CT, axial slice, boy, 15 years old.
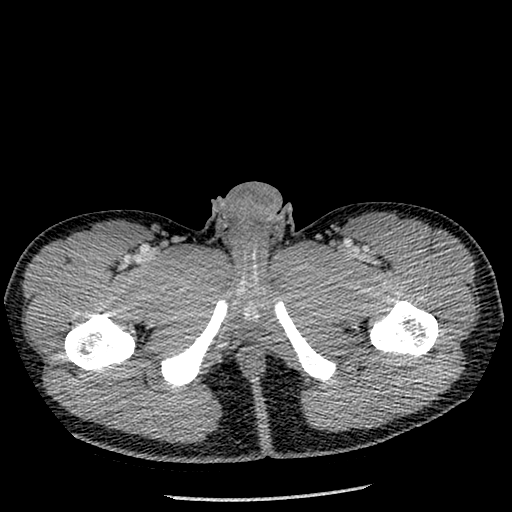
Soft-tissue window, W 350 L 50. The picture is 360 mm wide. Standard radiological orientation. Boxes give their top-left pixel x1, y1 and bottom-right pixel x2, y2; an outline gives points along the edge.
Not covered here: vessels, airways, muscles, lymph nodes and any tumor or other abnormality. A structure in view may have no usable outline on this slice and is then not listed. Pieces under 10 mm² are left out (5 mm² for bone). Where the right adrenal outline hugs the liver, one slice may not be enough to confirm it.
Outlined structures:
Right proximal femur at outline [97, 315, 106, 317, 121, 331, 127, 333, 133, 340, 133, 350, 124, 359, 95, 368, 84, 368, 69, 357, 65, 348, 65, 340, 71, 331]; about 12.9 cm² on this slice. The left proximal femur is at outline [403, 301, 430, 314, 436, 321, 436, 337, 424, 353, 415, 354, 398, 350, 381, 350, 372, 343, 370, 334, 374, 325, 381, 322, 397, 303]; about 12.6 cm² on this slice. Other bones: outline [220, 301, 222, 301, 226, 306, 225, 315, 203, 355, 197, 374, 193, 379, 182, 385, 174, 385, 170, 383, 162, 373, 162, 362, 167, 358, 182, 353, 193, 344, 206, 328, 217, 303]; outline [279, 302, 283, 304, 296, 329, 309, 346, 317, 354, 334, 364, 333, 372, 328, 379, 323, 380, 314, 377, 303, 368, 300, 363, 299, 356, 276, 314, 276, 305]. Outer skin contour: outline [245, 182, 262, 182, 276, 189, 295, 221, 303, 226, 349, 204, 399, 202, 439, 212, 466, 230, 491, 265, 502, 308, 495, 344, 469, 395, 425, 425, 366, 449, 325, 457, 180, 465, 126, 457, 100, 449, 74, 435, 36, 386, 10, 326, 4, 293, 21, 254, 50, 226, 90, 212, 139, 210, 196, 228, 206, 221, 219, 197].